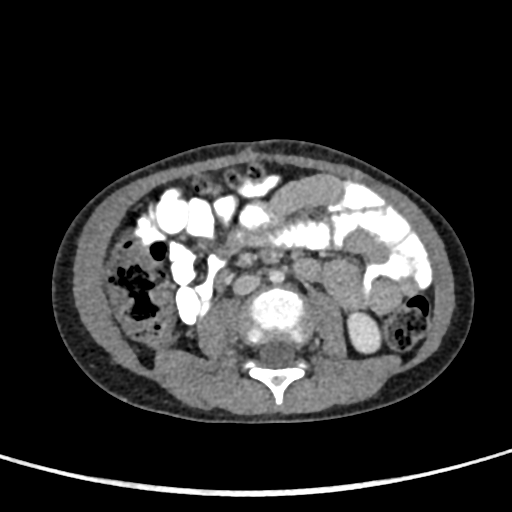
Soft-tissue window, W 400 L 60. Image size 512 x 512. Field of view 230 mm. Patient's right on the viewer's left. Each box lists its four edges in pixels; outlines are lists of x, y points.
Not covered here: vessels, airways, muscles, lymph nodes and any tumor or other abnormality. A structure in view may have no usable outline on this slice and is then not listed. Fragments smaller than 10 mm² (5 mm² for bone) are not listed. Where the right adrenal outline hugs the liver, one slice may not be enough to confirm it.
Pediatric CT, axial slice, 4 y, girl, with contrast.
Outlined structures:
Small intestine: outline (320, 172) (342, 174) (365, 183) (406, 217) (429, 252) (432, 286) (426, 291) (406, 295) (388, 315) (378, 318) (362, 310) (343, 309) (320, 283) (306, 281) (293, 265) (293, 261) (301, 257) (336, 258) (340, 255) (336, 251) (252, 248) (238, 253) (218, 271) (213, 284) (214, 301) (206, 315) (192, 325) (182, 323) (177, 315) (167, 262) (169, 241) (153, 239) (144, 244) (134, 235) (134, 222) (145, 205) (173, 184) (180, 184) (187, 193) (199, 196) (210, 194) (218, 183) (236, 190) (245, 178) (261, 181) (273, 173) (292, 178). Large intestine: outline (128, 227) (134, 239) (144, 247) (155, 241) (168, 245) (165, 265) (175, 329) (171, 342) (165, 346) (149, 346) (131, 338) (114, 318) (106, 299) (104, 262) (116, 238); left=191, top=174, right=213, bottom=193; outline (251, 162) (259, 162) (265, 167) (266, 173) (264, 177) (261, 179) (255, 179) (244, 176) (235, 188) (229, 186) (224, 178) (224, 172) (228, 168) (235, 168) (241, 175); left=382, top=294, right=430, bottom=353. Left kidney: left=347, top=312, right=382, bottom=354. Bones: outline (249, 362) (251, 362) (256, 367) (272, 370) (296, 368) (302, 365) (303, 375) (293, 380) (287, 385) (283, 391) (281, 402) (277, 403) (273, 392) (262, 381) (250, 375) (250, 369) (247, 366); left=250, top=330, right=260, bottom=341; left=252, top=288, right=301, bottom=330. The skin surface is at outline (264, 139) (312, 142) (361, 159) (412, 189) (443, 216) (463, 247) (473, 281) (473, 312) (460, 349) (436, 378) (407, 398) (372, 411) (324, 421) (191, 421) (141, 409) (114, 397) (79, 367) (56, 324) (52, 306) (52, 273) (68, 227) (94, 196) (138, 168) (199, 146).